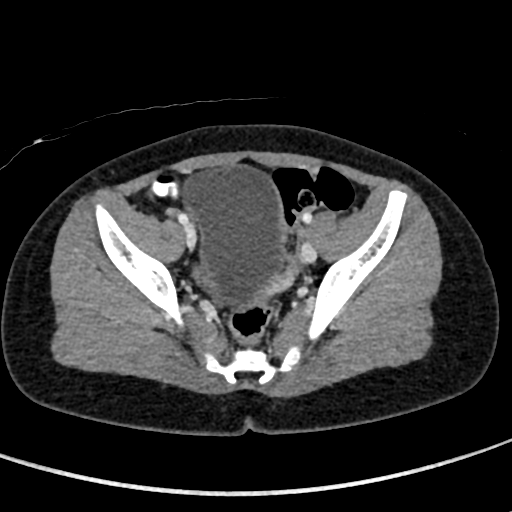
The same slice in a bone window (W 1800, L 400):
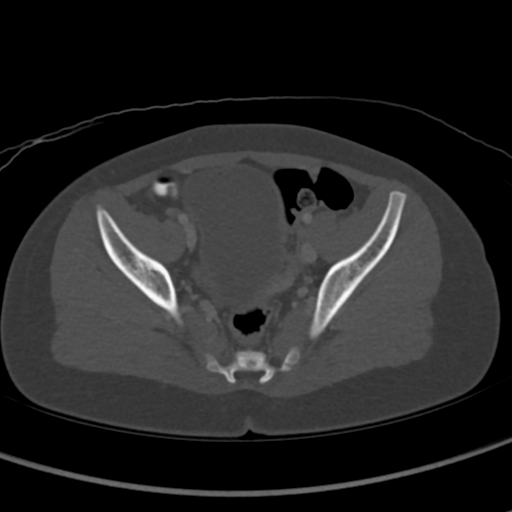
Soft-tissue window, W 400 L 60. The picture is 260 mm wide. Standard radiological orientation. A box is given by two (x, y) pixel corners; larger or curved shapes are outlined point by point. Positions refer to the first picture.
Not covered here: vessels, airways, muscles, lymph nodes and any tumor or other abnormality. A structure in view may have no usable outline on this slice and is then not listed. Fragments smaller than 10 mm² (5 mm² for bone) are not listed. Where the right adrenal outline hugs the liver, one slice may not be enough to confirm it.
CT, axial slice, girl aged 5, with contrast.
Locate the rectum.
At (227, 302)-(273, 344).
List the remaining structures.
Small bowel: (147, 171)-(180, 202)
Large bowel: (261, 292)-(274, 303); outline (322, 163) (338, 169) (351, 180) (356, 193) (355, 201) (349, 208) (340, 212) (331, 212) (323, 207) (313, 207) (303, 212) (291, 235) (292, 256) (286, 266) (287, 231) (280, 193) (272, 177) (271, 169) (312, 167)
Bladder: outline (236, 164) (252, 165) (267, 173) (279, 198) (284, 234) (284, 258) (280, 268) (260, 297) (242, 304) (221, 301) (206, 285) (200, 265) (198, 227) (180, 197) (182, 185) (191, 174)
Uterus with cervix: (268, 270)-(295, 292)
Bone: outline (100, 208) (110, 215) (124, 235) (138, 249) (165, 267) (175, 289) (179, 311) (177, 318) (171, 317) (147, 297) (114, 264) (106, 252) (100, 236) (96, 218) (96, 212); outline (244, 351) (259, 352) (264, 356) (266, 361) (273, 370) (273, 373) (269, 379) (264, 380) (262, 378) (261, 372) (257, 369) (241, 369) (235, 373) (232, 380) (228, 380) (219, 372) (213, 371) (208, 367) (208, 361) (210, 359) (213, 359) (222, 366) (229, 365) (234, 360) (237, 354); (283, 350)-(298, 369); outline (394, 191) (401, 192) (405, 201) (389, 248) (323, 330) (313, 336) (310, 333) (310, 327) (318, 291) (326, 273) (335, 263) (354, 252) (370, 237) (382, 218) (390, 194)
Body surface (skin): outline (260, 123) (312, 128) (387, 154) (425, 175) (459, 207) (481, 241) (494, 279) (499, 308) (495, 350) (478, 382) (461, 395) (437, 405) (374, 423) (311, 433) (234, 437) (173, 435) (118, 427) (61, 413) (27, 397) (1, 362) (1, 289) (20, 243) (41, 212) (77, 178) (125, 152) (203, 126)